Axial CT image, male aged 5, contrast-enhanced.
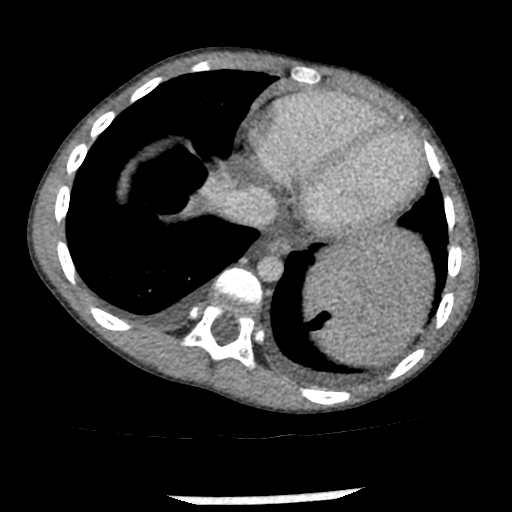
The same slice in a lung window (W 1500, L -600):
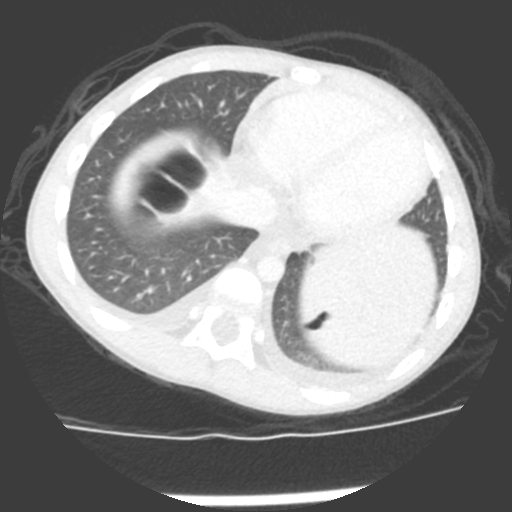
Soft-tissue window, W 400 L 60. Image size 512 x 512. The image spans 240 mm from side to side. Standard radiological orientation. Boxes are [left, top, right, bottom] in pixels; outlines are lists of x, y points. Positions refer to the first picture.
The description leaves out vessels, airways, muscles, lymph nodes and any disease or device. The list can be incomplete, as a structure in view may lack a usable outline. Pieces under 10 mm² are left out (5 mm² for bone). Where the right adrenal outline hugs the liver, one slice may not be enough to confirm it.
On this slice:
Spinal canal: [211, 313, 239, 342]. Left lung: outline 312,246 316,246 310,252 313,261 305,267 299,291 301,321 304,323 319,321 317,328 309,329 306,332 307,340 327,362 340,369 316,369 291,359 278,346 272,329 270,314 272,297 284,273 286,259 290,253 308,251; outline 433,179 436,180 441,193 443,213 447,225 447,244 445,246 447,272 445,281 437,294 436,268 430,248 424,240 424,235 399,223 400,218 426,194 426,189; about 13.1 cm² on this slice. Heart: outline 309,88 337,90 368,102 405,125 423,147 427,162 423,185 399,213 373,230 344,238 314,235 304,229 277,198 252,180 240,164 239,139 251,116 278,96; about 45.3 cm² on this slice. Thymus at outline 281,81 300,82 308,85 275,95 255,109 253,110 251,108 258,97 265,90; about 1.2 cm² on this slice. The esophagus is at [266, 237, 290, 253]. Liver: outline 227,167 234,169 239,174 241,178 240,185 229,190 224,195 218,211 194,211 193,210 196,202 210,180 220,170; outline 386,226 411,232 425,248 432,273 429,309 410,341 387,361 371,366 346,363 342,360 353,352 359,338 356,313 340,297 306,294 306,279 318,263 320,253 336,241 362,236; about 27.3 cm² on this slice. Spleen: [304, 296, 357, 359]; about 4.7 cm² on this slice. Large intestine: outline 179,139 203,146 220,162 185,213 163,225 141,227 129,218 124,208 129,176 134,167 151,152; about 12.6 cm² on this slice. Skeleton at [55, 186, 69, 221]; [57, 242, 74, 283]; [67, 144, 86, 173]; [91, 112, 113, 136]; outline 92,308 100,309 116,317 129,327 124,330 111,330 105,328 96,321 91,312; [131, 78, 160, 100]; outline 210,306 217,307 220,310 213,319 209,328 211,335 219,346 227,345 238,338 241,328 240,318 249,318 253,321 253,327 249,334 253,366 247,366 239,359 230,356 215,359 203,347 198,345 185,345 183,343 186,337 201,321 205,310; [191, 308, 197, 316]; [193, 62, 208, 70]; [216, 268, 261, 302]; [256, 331, 263, 339]; [291, 67, 319, 83]; [302, 389, 349, 404]; [390, 349, 423, 378]; [424, 142, 440, 176]; [437, 293, 453, 327]; [445, 197, 454, 228]; [448, 247, 462, 276]. Outer skin contour: outline 214,47 266,50 342,66 372,76 400,92 422,112 451,158 469,205 477,240 479,272 475,298 464,323 444,350 413,379 378,399 342,411 287,414 245,405 204,389 156,376 126,361 84,329 56,299 34,267 27,239 30,207 46,168 69,133 100,102 146,69 184,52.